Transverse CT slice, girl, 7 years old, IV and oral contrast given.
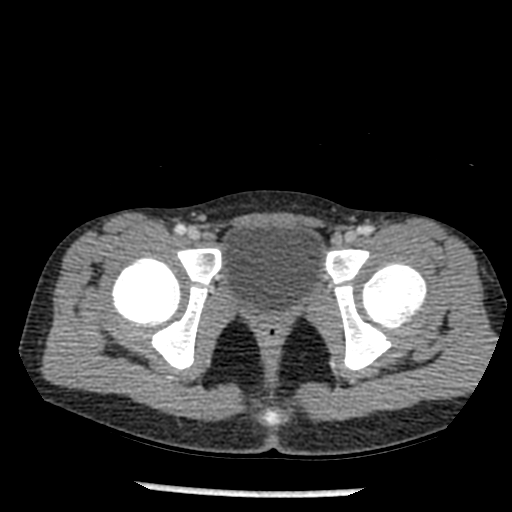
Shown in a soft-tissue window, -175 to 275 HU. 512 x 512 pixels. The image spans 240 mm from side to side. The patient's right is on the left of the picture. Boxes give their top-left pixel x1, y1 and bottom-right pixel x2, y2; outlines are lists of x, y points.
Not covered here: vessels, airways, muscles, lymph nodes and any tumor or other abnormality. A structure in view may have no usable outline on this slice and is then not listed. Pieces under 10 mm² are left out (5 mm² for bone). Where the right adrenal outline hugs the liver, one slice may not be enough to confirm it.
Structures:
Urinary bladder: outline [235, 226, 250, 230, 304, 228, 321, 237, 325, 266, 317, 286, 306, 300, 287, 311, 259, 313, 232, 298, 223, 282, 223, 246, 227, 231]
Rectum: x1=259 y1=320 x2=285 y2=350
Right femoral head: outline [139, 261, 154, 261, 162, 264, 171, 272, 176, 283, 176, 305, 166, 317, 158, 321, 131, 321, 120, 314, 112, 299, 112, 289, 119, 273, 126, 266]
Left femoral head: outline [391, 265, 401, 265, 411, 269, 421, 278, 425, 287, 425, 300, 421, 310, 410, 321, 397, 326, 384, 323, 372, 316, 364, 299, 364, 290, 368, 280]
Other bones: outline [192, 286, 206, 288, 207, 291, 195, 333, 193, 362, 188, 367, 178, 369, 171, 365, 152, 345, 152, 336, 182, 318, 187, 309, 190, 288]; x1=177 y1=248 x2=221 y2=285; x1=326 y1=249 x2=368 y2=283; outline [347, 285, 350, 285, 352, 288, 353, 302, 362, 321, 380, 331, 391, 344, 371, 363, 355, 370, 350, 369, 344, 363, 346, 338, 335, 292, 336, 287]
Skin surface: outline [253, 190, 302, 192, 354, 208, 426, 216, 463, 233, 482, 250, 501, 286, 505, 310, 483, 372, 464, 403, 442, 428, 414, 441, 363, 453, 323, 457, 278, 453, 237, 456, 191, 451, 140, 439, 66, 411, 41, 393, 24, 362, 21, 336, 42, 270, 68, 234, 90, 220, 121, 210, 186, 206]